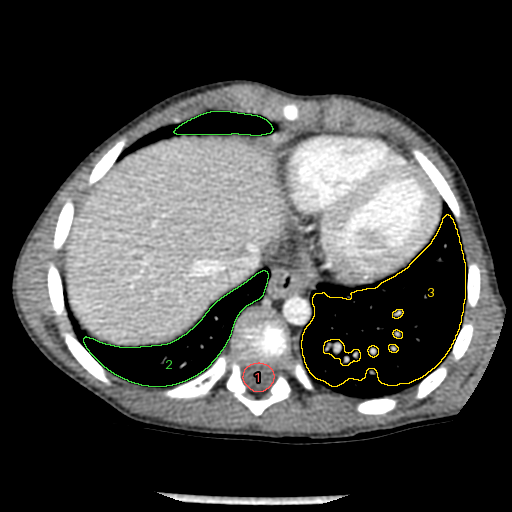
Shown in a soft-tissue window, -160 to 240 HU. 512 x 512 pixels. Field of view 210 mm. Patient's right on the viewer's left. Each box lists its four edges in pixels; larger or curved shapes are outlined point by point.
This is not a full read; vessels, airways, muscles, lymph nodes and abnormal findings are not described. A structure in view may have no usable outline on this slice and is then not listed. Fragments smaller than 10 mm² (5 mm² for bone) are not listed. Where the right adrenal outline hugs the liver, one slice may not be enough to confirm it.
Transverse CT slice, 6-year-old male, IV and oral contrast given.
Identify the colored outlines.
1: spinal canal
2: right lung
3: left lung
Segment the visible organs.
| Structure | Location |
|---|---|
| Spinal canal | outline (258, 362) (268, 365) (272, 369) (274, 374) (273, 382) (268, 388) (263, 391) (253, 391) (244, 383) (242, 378) (244, 369) (250, 364) |
| Right lung | outline (262, 270) (268, 273) (263, 295) (239, 313) (229, 339) (211, 364) (185, 381) (166, 386) (128, 381) (104, 367) (83, 342) (86, 336) (120, 347) (169, 343) (191, 329) (217, 300); outline (210, 111) (230, 111) (257, 115) (266, 119) (273, 129) (270, 133) (261, 135) (237, 133) (176, 134) (173, 132) (175, 128) (187, 120); 14.9 cm² |
| Left lung | outline (446, 214) (453, 219) (461, 244) (465, 262) (465, 299) (459, 329) (445, 356) (425, 375) (409, 383) (381, 383) (373, 368) (369, 368) (361, 380) (349, 378) (337, 386) (315, 378) (306, 367) (301, 348) (302, 334) (314, 315) (313, 295) (324, 292) (330, 297) (349, 299) (351, 292) (376, 287) (409, 265) (431, 242) with a hole (331, 339) (338, 339) (345, 352) (357, 349) (359, 359) (343, 365) (339, 358) (325, 353) (324, 343); 26.4 cm² |
| Heart | outline (330, 129) (360, 131) (395, 144) (420, 165) (440, 197) (439, 218) (424, 245) (395, 271) (356, 285) (334, 281) (310, 264) (294, 233) (284, 197) (281, 162) (289, 144) (302, 134); 32.0 cm² |
| Esophagus | left=274, top=270, right=298, bottom=295 |
| Liver | outline (190, 136) (241, 138) (262, 147) (272, 156) (285, 217) (285, 237) (274, 247) (249, 247) (234, 254) (227, 263) (229, 289) (173, 337) (141, 345) (104, 340) (79, 321) (66, 288) (66, 251) (78, 212) (98, 183) (126, 158) (156, 142); 55.6 cm² |
| Bones | left=48, top=266, right=63, bottom=314; left=54, top=202, right=73, bottom=248; outline (66, 334) (69, 334) (77, 341) (101, 367) (107, 381) (103, 381) (94, 376) (77, 360) (68, 347) (66, 342); outline (121, 141) (123, 142) (123, 145) (109, 169) (99, 179) (90, 183) (89, 179) (96, 164) (117, 143); outline (220, 358) (223, 358) (225, 361) (224, 371) (204, 394) (200, 394) (193, 397) (172, 397) (167, 394) (169, 391) (186, 384) (204, 374); outline (234, 365) (238, 366) (239, 368) (240, 379) (245, 388) (241, 394) (245, 398) (253, 401) (268, 399) (272, 395) (272, 387) (280, 377) (285, 380) (289, 387) (289, 392) (287, 396) (279, 401) (270, 404) (260, 414) (256, 415) (234, 394) (233, 391) (231, 391) (227, 387) (227, 383) (232, 374); outline (268, 325) (273, 328) (278, 328) (282, 331) (285, 340) (285, 347) (279, 354) (266, 354) (261, 349) (258, 349) (258, 340) (263, 335) (262, 333) (266, 326); left=284, top=105, right=297, bottom=119; left=296, top=365, right=311, bottom=388; left=358, top=399, right=395, bottom=414; outline (416, 151) (426, 157) (440, 173) (449, 186) (458, 205) (458, 215) (456, 215) (451, 209) (439, 192) (434, 182) (417, 159) (414, 153); left=418, top=368, right=446, bottom=397; left=453, top=325, right=472, bottom=359; left=468, top=265, right=480, bottom=305 |
| Skin surface | outline (235, 80) (258, 82) (297, 93) (343, 94) (379, 102) (424, 129) (458, 167) (487, 241) (504, 314) (497, 339) (477, 383) (452, 413) (339, 441) (223, 438) (180, 433) (122, 414) (50, 361) (25, 330) (13, 297) (16, 261) (34, 223) (70, 173) (105, 140) (163, 100) (191, 88) |